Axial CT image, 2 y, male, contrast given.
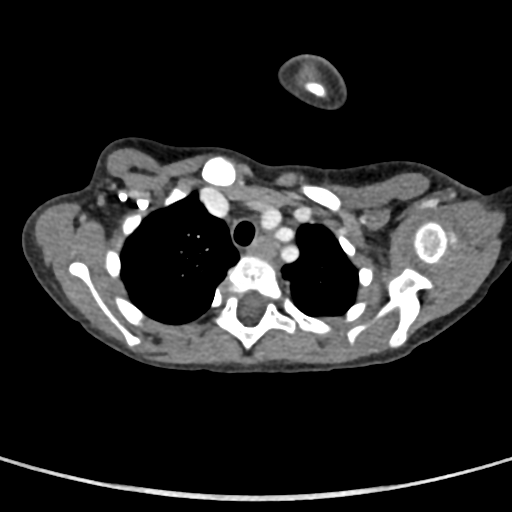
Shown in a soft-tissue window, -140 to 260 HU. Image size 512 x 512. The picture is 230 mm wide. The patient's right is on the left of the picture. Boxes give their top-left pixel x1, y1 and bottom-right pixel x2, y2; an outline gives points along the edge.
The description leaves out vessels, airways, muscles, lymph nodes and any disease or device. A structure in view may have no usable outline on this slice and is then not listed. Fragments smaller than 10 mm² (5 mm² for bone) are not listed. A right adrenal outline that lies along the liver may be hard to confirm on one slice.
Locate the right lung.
Outline [194, 192, 207, 212, 225, 223, 232, 238, 234, 231, 240, 228, 240, 241, 232, 240, 238, 258, 215, 287, 213, 298, 203, 313, 183, 323, 165, 323, 147, 315, 132, 301, 121, 276, 121, 253, 127, 239, 146, 217].
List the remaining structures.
- Spinal canal: x1=237 y1=291 x2=265 y2=325
- Left lung: outline [305, 224, 327, 229, 357, 272, 353, 301, 342, 313, 309, 315, 300, 309, 294, 300, 292, 282, 285, 276, 284, 269, 300, 257, 297, 234]
- Esophagus: x1=252 y1=235 x2=275 y2=257
- Bones: outline [75, 263, 82, 264, 87, 269, 89, 281, 101, 302, 123, 328, 136, 339, 134, 343, 130, 343, 122, 332, 118, 329, 117, 326, 112, 321, 110, 321, 98, 303, 90, 286, 71, 271, 71, 266]; x1=106 y1=253 x2=119 y2=274; x1=118 y1=300 x2=140 y2=323; x1=124 y1=216 x2=138 y2=231; x1=170 y1=190 x2=182 y2=200; x1=203 y1=158 x2=235 y2=186; x1=214 y1=292 x2=219 y2=304; outline [231, 299, 236, 302, 235, 313, 238, 321, 247, 327, 257, 325, 269, 306, 273, 306, 281, 314, 285, 314, 285, 306, 287, 303, 290, 303, 303, 314, 322, 322, 326, 326, 326, 329, 320, 333, 301, 327, 296, 327, 291, 331, 273, 327, 266, 330, 251, 344, 246, 345, 235, 335, 223, 328, 218, 322, 226, 304]; x1=230 y1=257 x2=279 y2=297; x1=305 y1=187 x2=338 y2=208; x1=310 y1=84 x2=322 y2=93; x1=341 y1=239 x2=353 y2=253; x1=348 y1=305 x2=363 y2=319; x1=350 y1=327 x2=359 y2=337; x1=360 y1=269 x2=371 y2=283; outline [406, 270, 416, 272, 424, 277, 429, 284, 416, 293, 419, 305, 418, 312, 408, 327, 402, 342, 395, 345, 392, 343, 391, 338, 399, 325, 400, 312, 396, 308, 386, 311, 384, 308, 390, 298, 391, 282]; x1=415 y1=224 x2=445 y2=261
- Skin surface: outline [125, 138, 146, 138, 182, 146, 221, 147, 271, 164, 345, 167, 383, 161, 416, 162, 477, 189, 494, 190, 510, 186, 510, 269, 463, 317, 406, 355, 386, 363, 299, 373, 224, 373, 169, 369, 137, 361, 106, 345, 72, 319, 41, 286, 23, 248, 24, 228, 32, 213, 46, 201, 82, 185, 104, 150]; outline [301, 55, 320, 57, 337, 70, 344, 84, 343, 98, 337, 105, 330, 108, 316, 107, 298, 99, 286, 89, 281, 79, 282, 68, 289, 60]